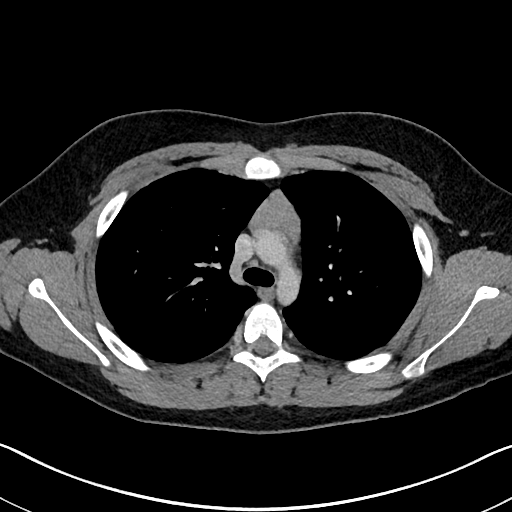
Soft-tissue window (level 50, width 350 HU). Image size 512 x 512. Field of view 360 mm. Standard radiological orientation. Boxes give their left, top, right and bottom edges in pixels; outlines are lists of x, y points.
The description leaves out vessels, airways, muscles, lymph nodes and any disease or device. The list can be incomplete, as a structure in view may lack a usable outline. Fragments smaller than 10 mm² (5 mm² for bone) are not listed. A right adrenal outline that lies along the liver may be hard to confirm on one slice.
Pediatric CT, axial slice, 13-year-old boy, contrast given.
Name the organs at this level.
Spinal canal, right lung, left lung, thymus and esophagus.
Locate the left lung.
Outline (307, 172) (344, 172) (374, 188) (403, 217) (419, 263) (419, 292) (401, 324) (383, 344) (352, 359) (331, 357) (306, 346) (284, 316) (284, 310) (299, 298) (306, 274) (302, 219) (281, 184) (285, 178) with a hole (336, 214) (342, 219) (340, 230) (337, 233) (335, 232) with a hole (331, 261) (335, 265) (329, 270) (327, 265) with a hole (332, 294) (336, 298) (329, 302) (327, 297); 93.0 cm².
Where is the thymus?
Outline (277, 189) (281, 191) (293, 207) (299, 223) (299, 240) (293, 246) (286, 234) (278, 227) (261, 227) (252, 232) (248, 225) (260, 205) (273, 191); 7.7 cm².
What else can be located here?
- Spinal canal: outline (262, 337) (268, 338) (273, 346) (271, 352) (266, 355) (261, 355) (254, 350) (255, 342)
- Right lung: outline (186, 170) (211, 170) (224, 176) (258, 182) (268, 190) (237, 234) (227, 269) (235, 284) (253, 291) (255, 301) (243, 312) (227, 340) (210, 353) (188, 361) (162, 361) (134, 348) (108, 318) (98, 294) (96, 258) (104, 235) (135, 194) (157, 180) with a hole (212, 260) (219, 261) (222, 268) (197, 268) (193, 264) (195, 261) with a hole (197, 275) (201, 275) (204, 280) (185, 288) (184, 286); 114.5 cm²
- Esophagus: outline (261, 287) (274, 287) (274, 298) (268, 301) (261, 299) (257, 293) (257, 289); 1.1 cm²
- Bones: outline (36, 278) (40, 279) (43, 282) (48, 297) (63, 316) (81, 335) (106, 358) (108, 361) (107, 365) (105, 365) (98, 355) (62, 321) (57, 312) (47, 301) (35, 297) (30, 293) (28, 287); outline (123, 192) (125, 193) (125, 198) (121, 207) (107, 228) (101, 234) (98, 235) (97, 224) (100, 214) (106, 205) (113, 198); outline (97, 324) (106, 328) (132, 350) (141, 360) (146, 369) (138, 369) (123, 362) (104, 342) (98, 331); outline (280, 349) (290, 354) (293, 354) (297, 357) (298, 360) (294, 362) (281, 363) (269, 371) (265, 376) (264, 380) (262, 380) (260, 376) (249, 366) (240, 361) (237, 362) (233, 358) (236, 354) (245, 351) (250, 353) (254, 357) (263, 359) (274, 355); outline (260, 304) (267, 304) (270, 306) (279, 318) (281, 324) (280, 345) (275, 343) (264, 332) (261, 332) (258, 337) (252, 342) (246, 341) (244, 337) (246, 321) (254, 307); outline (257, 157) (271, 160) (279, 169) (279, 173) (271, 177) (248, 177) (246, 173) (246, 165) (250, 160); outline (378, 354) (387, 354) (389, 356) (389, 359) (384, 365) (375, 371) (367, 373) (354, 372) (348, 367) (348, 364) (350, 362); outline (482, 286) (496, 288) (498, 290) (497, 295) (492, 298) (483, 298) (477, 301) (473, 305) (459, 327) (429, 353) (423, 364) (423, 371) (421, 373) (419, 371) (419, 368) (422, 363) (422, 360) (420, 359) (409, 368) (408, 371) (410, 372) (410, 375) (406, 376) (403, 373) (403, 370) (424, 352) (438, 343) (457, 325) (471, 305) (477, 290); outline (417, 226) (425, 234) (431, 248) (432, 265) (429, 274) (423, 268) (414, 244) (413, 233) (414, 229)
- Skin surface: outline (172, 108) (255, 122) (280, 122) (340, 111) (375, 112) (409, 120) (446, 140) (488, 179) (511, 192) (511, 374) (402, 415) (303, 431) (256, 434) (138, 421) (111, 411) (1, 355) (0, 201) (102, 122) (124, 114)